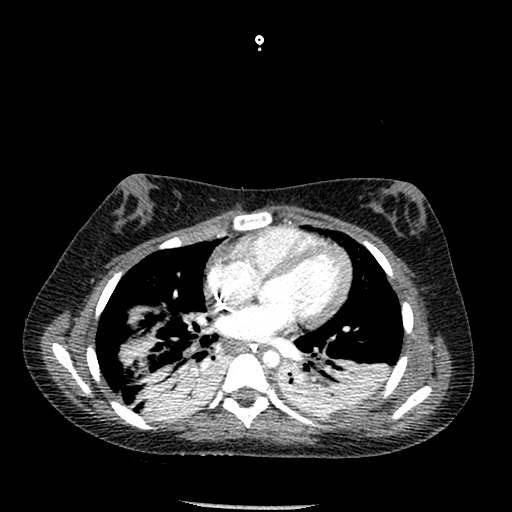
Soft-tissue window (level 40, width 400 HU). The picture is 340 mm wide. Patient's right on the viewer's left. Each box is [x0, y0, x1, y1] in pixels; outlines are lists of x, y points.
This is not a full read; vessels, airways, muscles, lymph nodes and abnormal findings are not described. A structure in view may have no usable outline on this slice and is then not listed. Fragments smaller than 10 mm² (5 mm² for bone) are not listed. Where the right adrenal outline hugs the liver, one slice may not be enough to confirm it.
Pediatric CT, axial slice, female aged 10, with intravenous contrast.
Anatomy:
- Vertebral canal: [234, 388, 256, 404]
- Right lung: outline 199,242 212,245 201,277 205,308 178,314 192,335 178,359 154,366 154,361 170,349 166,340 158,335 172,317 164,301 136,303 125,311 125,323 130,332 119,344 116,357 123,369 125,386 130,391 128,399 121,390 115,391 109,385 100,368 96,333 102,313 122,277 141,260 160,250 with a hole 172,335 179,339 170,343 168,338; [141, 316, 155, 327]; [201, 336, 214, 345]; area 35.6 cm²
- Left lung: outline 333,232 347,235 374,258 397,298 402,335 399,354 392,364 331,357 327,350 336,338 335,333 321,347 314,345 309,351 303,351 296,344 301,336 317,330 334,317 348,299 352,287 352,259 346,248 331,236 with a hole 343,325 358,326 359,329 345,334 341,331; area 28.8 cm²
- Heart: outline 271,226 299,228 339,245 351,262 349,290 339,309 306,333 281,339 232,337 217,328 208,312 203,292 206,264 212,252 227,239; area 60.7 cm²
- Esophagus: [244, 341, 263, 352]
- Right breast: outline 134,173 213,184 227,190 231,201 221,213 130,247 92,271 80,273 72,270 68,264 68,249 73,239 120,181; area 37.9 cm²
- Left breast: outline 362,177 407,182 425,197 437,217 449,253 449,266 441,277 420,277 370,230 305,207 294,197 294,190 303,184; area 36.1 cm²
- Bone: outline 55,343 61,346 67,352 69,359 71,361 71,365 81,380 87,385 89,392 87,393 82,389 72,376 71,372 56,358 52,348 53,344; [86, 348, 99, 379]; outline 116,274 120,275 119,278 105,305 101,311 98,314 96,314 96,306 98,300 107,283; outline 113,402 116,402 124,406 138,415 148,427 142,428 127,422 116,413 112,406; [161, 237, 181, 247]; [210, 392, 221, 407]; outline 242,355 250,355 258,362 263,370 263,375 268,384 268,388 273,390 276,397 287,408 304,418 306,421 298,419 277,407 270,400 267,393 261,392 250,386 243,385 231,391 225,391 223,389 222,386 226,380 231,361; outline 259,396 262,396 267,399 267,406 256,415 248,427 235,414 223,406 224,400 226,398 231,398 240,407 249,408 254,404; [234, 212, 271, 229]; outline 364,242 368,242 382,253 391,268 392,273 390,275 378,262 374,255 364,244; outline 403,358 405,359 405,367 403,372 395,386 387,394 386,392 388,389 388,382 398,363; outline 426,386 429,387 431,390 424,399 416,405 412,406 399,417 393,417 394,413 407,401 413,393; [402, 303, 413, 330]
- Body surface (skin): outline 130,173 173,176 230,188 279,188 340,178 389,178 416,187 431,206 445,236 471,332 473,382 462,406 438,433 417,445 387,455 353,459 150,455 116,447 77,427 48,401 32,379 22,349 24,324 36,295 71,240